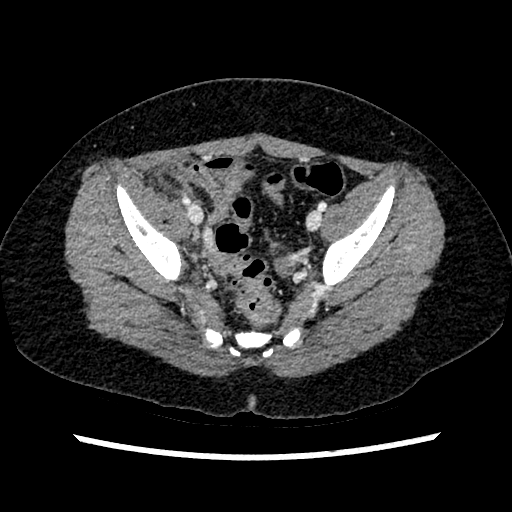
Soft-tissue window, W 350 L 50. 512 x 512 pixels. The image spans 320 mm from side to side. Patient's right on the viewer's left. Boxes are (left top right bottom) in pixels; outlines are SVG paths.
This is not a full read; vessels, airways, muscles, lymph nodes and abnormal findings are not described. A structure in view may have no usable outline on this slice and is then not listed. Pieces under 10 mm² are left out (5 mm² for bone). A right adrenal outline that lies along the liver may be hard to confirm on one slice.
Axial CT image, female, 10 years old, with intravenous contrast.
On this slice:
- Small intestine: outline M220 156H239L249 159L257 164V170L242 189L230 198L229 216L209 226L207 221L213 210L212 201L206 190L199 183L186 179L183 173L196 160L209 161Z; outline M275 170L281 171L287 177L286 184L281 189V194L285 202L284 208L280 207L273 202L263 192L261 187L263 177L266 174Z
- Large intestine: outline M240 194L248 196L254 205L249 229L253 241L249 250L265 259L276 283L272 298L248 320L244 319L234 306L224 265L213 240L215 227L232 215L231 201Z; outline M265 226H268L271 229L272 238L276 242H284L286 244L287 251L284 253L274 255L269 254L266 251L261 236L262 229Z; outline M331 159L338 162L345 173V187L338 196L332 198L328 197L315 191L300 188L293 183L291 179L292 167L301 163L318 162Z
- Rectum: outline M273 301H277L281 304V313L278 319L269 325H255L254 317L265 306Z
- Gonad (ovary): outline M284 256H291L296 260V265L293 272L287 277L281 276L273 266V263L277 258Z
- Skeleton: outline M118 186L125 190L143 218L156 231L176 246L180 255L181 264L179 273L174 279H168L157 271L136 245L125 224L119 207L117 200Z; (206 329 221 346); (230 348 239 355); outline M251 332L266 334L270 337L263 344L258 346L245 347L241 345L238 342L236 335Z; (264 350 271 355); (283 329 299 346); outline M391 186L394 189V196L386 220L378 236L345 277L327 286L323 275V262L328 248L354 232L368 218Z
- Outer skin contour: outline M220 78H286L326 85L386 110L428 138L479 192L510 242V297L496 331L473 350L428 373L391 401L346 415L295 421L273 420L252 413L213 417L163 407L66 381L30 361L16 343L1 297V235L41 180L93 128L163 92Z